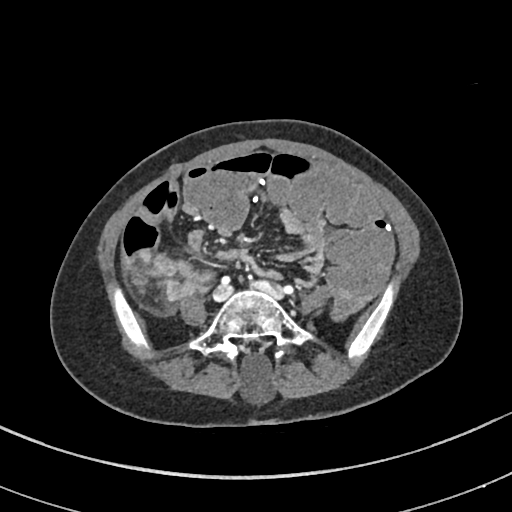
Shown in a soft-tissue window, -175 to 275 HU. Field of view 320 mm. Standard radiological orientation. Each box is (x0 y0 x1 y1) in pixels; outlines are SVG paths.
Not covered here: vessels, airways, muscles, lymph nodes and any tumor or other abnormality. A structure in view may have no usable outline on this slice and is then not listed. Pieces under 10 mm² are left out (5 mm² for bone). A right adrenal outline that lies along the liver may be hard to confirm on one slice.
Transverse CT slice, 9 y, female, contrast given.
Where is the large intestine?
Outline M170 177L175 178L178 186L177 209L169 223L163 219L159 224L160 238L149 270V282L144 285H134L126 279L122 270L120 255L122 231L128 218L145 196L159 183Z; outline M262 151L307 156L347 170L370 191L391 224L394 253L389 279L363 309L342 322L330 317L332 300L326 278L332 262L326 247L332 227L324 215L311 220L301 219L291 209L273 203L266 188L260 184L247 197L248 212L243 224L230 235H225L184 200L183 177L189 170L230 156Z; 76.4 cm².
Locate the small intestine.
Outline M159 251L207 268L215 272L218 275V279L213 287L203 295L194 294L171 303L154 301L142 294L139 288L151 283V269L155 256Z; (181 204 198 215); (184 229 203 257); outline M241 239L247 243H252L251 247L248 250V253L260 268L265 270H276L280 272L284 278L272 279L261 277L257 275L254 272L253 268L244 261L238 259L224 260L215 256V254L219 251L237 248L240 245L238 241Z; (259 188 267 202); outline M281 209L290 211L294 216L304 222L324 218L329 225L330 233L325 242L323 266L316 283L311 287H303L294 280L295 278L307 282L310 280L309 273L299 262L280 261L272 256L298 252L304 248L302 237L299 234L288 233L285 230L279 213Z; 24.0 cm².
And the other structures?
- Bones: outline M117 290L120 291L125 302L131 310L147 346L143 344L138 345L132 341L126 333L116 310L114 296Z; outline M250 290L261 292L274 300L290 319L311 337L300 344L278 345L270 334H259L256 337L231 336L227 339L237 349L233 358L221 350L204 353L190 347L191 342L210 328L227 298Z; outline M389 286H391L392 291L391 303L379 329L368 348L363 353L350 357L349 349L352 342L379 305Z
- Skin surface: outline M277 118L312 122L351 138L389 167L429 209L443 234L461 287L463 311L453 347L438 365L392 395L328 419L269 427L200 428L151 423L110 409L89 394L66 370L54 347L50 328L54 284L80 226L129 170L167 144L219 124Z